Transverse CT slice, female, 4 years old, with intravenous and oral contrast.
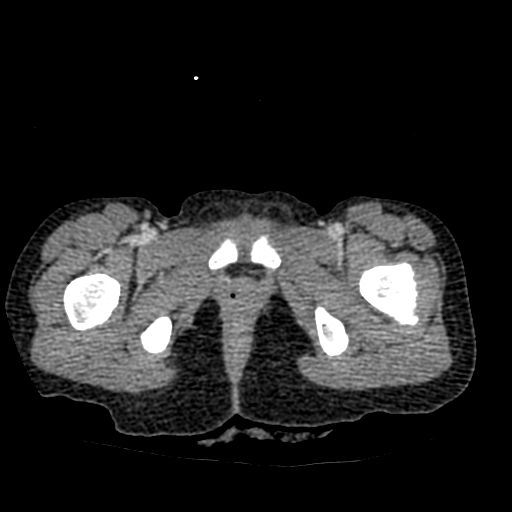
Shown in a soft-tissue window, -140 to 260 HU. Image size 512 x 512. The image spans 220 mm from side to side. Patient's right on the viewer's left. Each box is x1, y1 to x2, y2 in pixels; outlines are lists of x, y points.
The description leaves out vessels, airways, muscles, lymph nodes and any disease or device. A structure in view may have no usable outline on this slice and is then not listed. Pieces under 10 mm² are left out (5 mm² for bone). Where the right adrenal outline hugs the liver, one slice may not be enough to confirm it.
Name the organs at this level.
Upper right femur, rectum and upper left femur.
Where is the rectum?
At x1=223 y1=289 x2=260 y2=346; area 3.1 cm².
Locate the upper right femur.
At x1=64 y1=274 x2=119 y2=329; area 4.6 cm².
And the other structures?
- Upper left femur: outline [391, 263, 406, 263, 413, 271, 417, 290, 414, 314, 418, 317, 414, 324, 406, 324, 394, 319, 370, 304, 360, 292, 360, 278, 366, 270]; area 5.0 cm²
- Remaining bones: x1=140 y1=316 x2=171 y2=353; outline [228, 239, 235, 245, 237, 252, 236, 259, 221, 267, 212, 269, 208, 263, 210, 258]; x1=251 y1=236 x2=280 y2=268; x1=315 y1=307 x2=348 y2=356
- Body surface (skin): outline [215, 189, 282, 192, 318, 207, 331, 206, 353, 197, 387, 198, 414, 204, 436, 216, 451, 233, 459, 249, 473, 317, 475, 363, 463, 390, 441, 407, 424, 413, 374, 414, 298, 438, 241, 435, 214, 443, 176, 436, 130, 435, 119, 429, 101, 409, 43, 391, 23, 361, 4, 306, 6, 287, 14, 265, 38, 226, 57, 209, 78, 200, 135, 197, 163, 209, 172, 209, 195, 194]